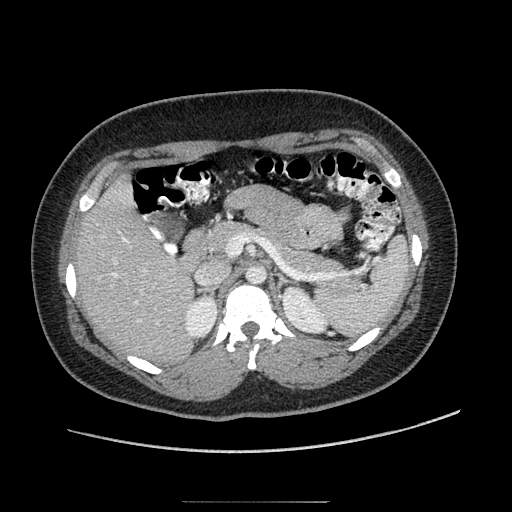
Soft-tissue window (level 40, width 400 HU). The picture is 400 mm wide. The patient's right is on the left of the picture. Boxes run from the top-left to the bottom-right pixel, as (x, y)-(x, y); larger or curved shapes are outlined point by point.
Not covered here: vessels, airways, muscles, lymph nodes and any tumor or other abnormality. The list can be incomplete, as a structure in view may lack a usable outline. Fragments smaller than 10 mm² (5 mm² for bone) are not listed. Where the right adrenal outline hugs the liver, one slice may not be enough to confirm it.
CT, axial slice, 16-year-old girl, with intravenous and oral contrast.
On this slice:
Liver: outline (127, 172) (131, 199) (138, 217) (160, 248) (188, 274) (193, 285) (193, 296) (183, 315) (183, 329) (193, 347) (190, 354) (177, 363) (157, 363) (118, 346) (95, 323) (82, 299) (77, 267) (82, 225) (100, 196); 86.0 cm²
Large intestine: outline (197, 160) (219, 162) (224, 167) (226, 175) (206, 202) (196, 206) (183, 204) (156, 211) (151, 215) (154, 227) (177, 246) (177, 252) (172, 255) (138, 212) (132, 194) (132, 178) (140, 168) (188, 164); outline (334, 151) (355, 154) (381, 177) (397, 198) (401, 221) (378, 253) (363, 253) (355, 233) (356, 222) (362, 215) (362, 205) (355, 199) (327, 188) (323, 179) (313, 177) (306, 182) (298, 182) (285, 175) (250, 175) (243, 172) (250, 160) (262, 155) (279, 158) (300, 155) (318, 157); 62.2 cm²
Gallbladder: (153, 212)-(184, 240); 3.9 cm²
Duodenum: (181, 229)-(203, 271); 4.3 cm²
Right kidney: (186, 295)-(217, 338); 6.6 cm²
Right adrenal gland: (195, 284)-(218, 296)
Pancreas: outline (226, 221) (238, 222) (258, 228) (293, 249) (323, 256) (339, 262) (343, 267) (336, 271) (303, 271) (296, 269) (283, 259) (267, 238) (254, 233) (234, 235) (227, 241) (223, 251) (211, 248) (207, 242) (207, 235) (210, 229) (215, 224); (323, 276)-(362, 293); 16.1 cm²
Small intestine: outline (258, 183) (270, 184) (306, 205) (321, 203) (334, 211) (348, 205) (351, 217) (343, 227) (342, 238) (332, 245) (316, 249) (297, 248) (248, 219) (242, 210) (226, 210) (223, 200) (230, 192) (243, 185); 30.1 cm²
Spinal canal: (242, 322)-(258, 335)
Left adrenal gland: (276, 273)-(296, 291)
Left kidney: (282, 286)-(327, 333); 8.4 cm²
Spleen: outline (396, 235) (405, 238) (407, 250) (406, 276) (399, 295) (388, 310) (368, 329) (351, 336) (339, 332) (320, 311) (315, 299) (316, 290) (351, 295) (368, 287) (371, 284) (372, 269) (384, 257) (388, 244); 25.4 cm²
Bones: (65, 265)-(76, 296); (80, 195)-(94, 210); outline (129, 356) (134, 356) (149, 362) (160, 370) (159, 373) (151, 373) (136, 367) (129, 361); outline (244, 285) (259, 288) (265, 293) (268, 297) (270, 308) (276, 316) (275, 318) (279, 318) (283, 322) (292, 334) (291, 336) (281, 333) (281, 338) (274, 343) (269, 338) (255, 338) (260, 326) (255, 321) (248, 320) (240, 326) (240, 330) (246, 338) (244, 340) (236, 340) (232, 351) (229, 351) (227, 348) (230, 343) (229, 332) (222, 340) (216, 343) (218, 327) (223, 322) (226, 314) (228, 295) (234, 289); (248, 344)-(258, 369); outline (374, 328) (378, 328) (379, 330) (376, 336) (369, 343) (358, 349) (351, 350) (349, 348) (362, 335); (385, 169)-(400, 186); (411, 235)-(421, 263)
Skin surface: outline (262, 88) (320, 90) (359, 100) (393, 121) (429, 160) (449, 199) (457, 237) (453, 289) (433, 340) (417, 363) (387, 387) (350, 403) (301, 415) (229, 421) (186, 419) (127, 405) (92, 391) (60, 363) (44, 334) (36, 308) (30, 265) (32, 233) (40, 202) (52, 177) (83, 136) (119, 112) (177, 96)